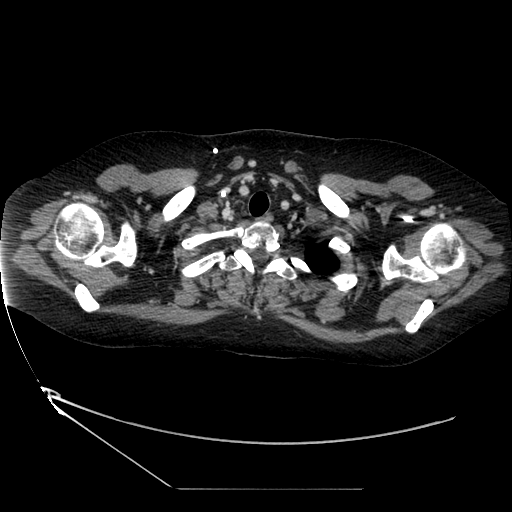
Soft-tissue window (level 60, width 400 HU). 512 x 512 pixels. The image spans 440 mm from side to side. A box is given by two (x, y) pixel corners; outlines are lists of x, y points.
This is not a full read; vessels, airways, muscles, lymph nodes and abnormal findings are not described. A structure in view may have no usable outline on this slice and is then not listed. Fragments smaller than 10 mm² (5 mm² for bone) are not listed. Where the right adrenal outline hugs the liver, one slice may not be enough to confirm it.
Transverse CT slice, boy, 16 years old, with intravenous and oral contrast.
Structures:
- Spinal canal: (249, 247)-(268, 266)
- Left lung: (306, 244)-(337, 273)
- Esophagus: (259, 215)-(271, 220)
- Bones: outline (74, 203) (85, 204) (97, 213) (103, 224) (103, 244) (115, 244) (120, 239) (122, 226) (125, 223) (129, 225) (134, 232) (136, 245) (135, 258) (131, 265) (124, 265) (119, 261) (111, 261) (102, 266) (85, 265) (80, 259) (70, 259) (64, 255) (56, 246) (53, 220) (66, 206) with a hole (105, 249) (111, 254) (107, 260) (100, 257); outline (78, 284) (82, 284) (88, 289) (92, 297) (99, 305) (97, 309) (87, 311) (80, 305) (74, 294) (75, 288); outline (186, 184) (190, 185) (193, 188) (194, 193) (192, 199) (178, 215) (172, 219) (165, 219) (163, 214) (164, 207) (178, 192) (183, 189); outline (260, 221) (267, 222) (274, 228) (278, 235) (277, 242) (279, 246) (277, 249) (269, 251) (266, 248) (266, 242) (261, 239) (254, 247) (245, 248) (253, 264) (252, 271) (248, 271) (243, 266) (232, 271) (223, 271) (219, 263) (216, 262) (198, 275) (193, 277) (184, 275) (183, 270) (187, 265) (209, 254) (222, 252) (227, 259) (236, 250) (243, 247) (242, 240) (237, 234) (213, 238) (192, 249) (185, 249) (182, 246) (182, 242) (186, 238) (201, 232) (211, 233) (224, 229) (230, 230) (239, 226) (245, 229); outline (276, 256) (282, 258) (293, 269) (295, 276) (292, 279) (283, 277) (274, 271) (266, 271) (266, 268) (269, 263); (291, 258)-(308, 271); outline (322, 184) (326, 185) (331, 191) (337, 194) (348, 207) (349, 212) (347, 217) (340, 217) (336, 215) (323, 204) (319, 194) (319, 188); (329, 237)-(349, 253); (333, 273)-(357, 291); outline (435, 224) (447, 224) (456, 233) (465, 255) (462, 264) (456, 269) (439, 274) (437, 279) (433, 281) (415, 281) (401, 275) (386, 279) (382, 271) (382, 263) (388, 248) (393, 246) (405, 259) (418, 255) (420, 253) (420, 242) (424, 234); outline (427, 299) (430, 300) (433, 304) (432, 311) (424, 318) (415, 331) (408, 331) (406, 329) (406, 324) (415, 315) (420, 305)
- Skin surface: outline (256, 128) (330, 138) (390, 140) (432, 154) (482, 184) (503, 203) (509, 216) (511, 271) (509, 295) (504, 306) (417, 361) (378, 367) (325, 359) (254, 357) (201, 347) (100, 347) (63, 335) (5, 304) (0, 283) (1, 219) (9, 196) (21, 184) (122, 134) (146, 130) (223, 134)